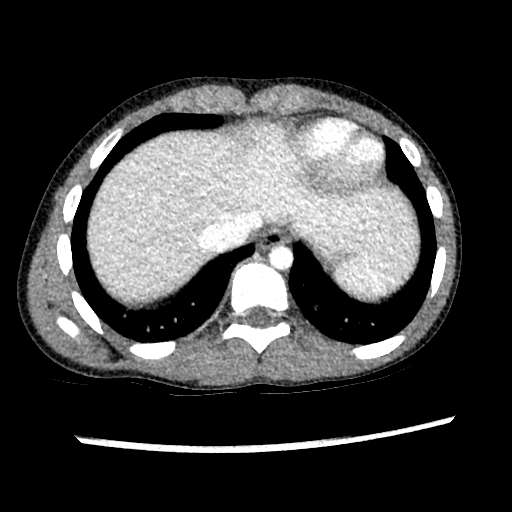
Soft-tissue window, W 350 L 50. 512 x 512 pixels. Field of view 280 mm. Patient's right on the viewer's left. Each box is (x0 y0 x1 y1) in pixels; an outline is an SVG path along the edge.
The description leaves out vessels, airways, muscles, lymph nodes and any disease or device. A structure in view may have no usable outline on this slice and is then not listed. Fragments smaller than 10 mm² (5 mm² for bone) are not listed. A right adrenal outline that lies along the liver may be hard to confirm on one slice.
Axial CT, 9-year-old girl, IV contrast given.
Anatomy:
The right lung is at outline M161 114H211L219 121L215 125L159 131L128 149L103 174L93 191L83 232L87 261L97 284L122 310L123 319L126 320L132 312L155 314L153 317L156 318L159 312L183 300L211 265L245 248L249 247L251 251L229 263L231 270L221 297L198 325L174 333L164 323L159 322L155 329L147 323L137 334L125 335L94 310L78 282L72 257L74 217L84 191L112 149L135 128Z; 21.6 cm². Liver at outline M257 121L277 122L287 129L307 171L323 190L349 193L386 182L407 199L417 223L419 252L404 282L393 289L365 255H354L330 269L321 255L293 231L268 221L257 211L249 210L208 225L199 232V247L213 254L170 292L138 303L123 301L109 292L90 259L87 231L98 192L112 169L134 149L164 134L214 132L227 126Z; 102.0 cm². Spinal canal: (241 306 274 328). The esophagus is at (257 228 291 250); 1.7 cm². Left lung: outline M386 139L399 147L423 189L433 223L435 256L421 304L400 329L376 341H346L329 335L312 322L294 297L290 288L294 248H305L331 286L363 306L385 308L410 288L424 257L422 224L412 198L388 174Z; 23.3 cm². Heart: outline M313 115L346 118L380 138L385 158L376 181L350 191L337 192L322 187L315 180L302 159L293 136L296 123Z; 16.2 cm². Spleen at (335 257 389 300); 4.9 cm². Bones at (56 234 71 274); (57 317 78 336); (63 185 81 221); outline M73 292L78 293L96 315L102 331L101 333L92 328L80 315L72 299Z; outline M118 129L121 131L116 142L102 161L97 166L92 168L90 166L92 154L96 148L110 134Z; (130 342 174 359); outline M282 322L288 325L289 332L286 335L280 336L272 340L260 352H258L243 338L237 336L225 338L223 336L224 332L233 323L240 325H248L252 328L265 329L272 326H276Z; (232 263 287 313); outline M395 336H403V340L391 351L378 357L361 359L353 351L355 348L374 344Z; outline M402 138H405L410 141L419 152L420 162L418 165H414L402 150L400 145V141Z; (427 186 442 217); outline M441 247L445 250L446 255L444 272L436 292L432 295V273L437 252Z. Skin surface at outline M202 76L317 78L344 84L383 103L428 146L445 173L455 198L461 230V264L449 310L434 335L417 352L376 373L343 381L296 387L258 385L229 391H196L141 379L82 376L55 363L36 345L19 312L17 277L30 226L55 171L77 142L128 98L165 82Z.